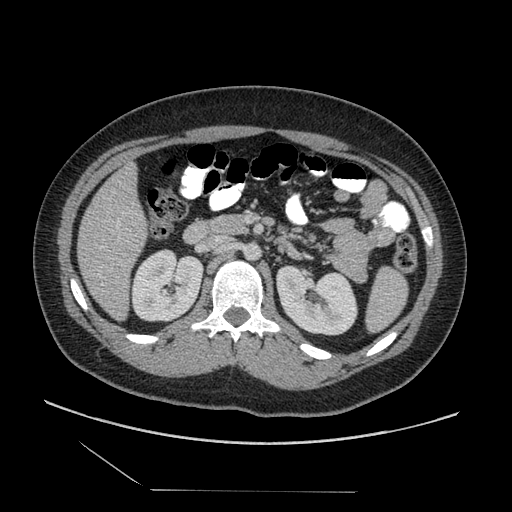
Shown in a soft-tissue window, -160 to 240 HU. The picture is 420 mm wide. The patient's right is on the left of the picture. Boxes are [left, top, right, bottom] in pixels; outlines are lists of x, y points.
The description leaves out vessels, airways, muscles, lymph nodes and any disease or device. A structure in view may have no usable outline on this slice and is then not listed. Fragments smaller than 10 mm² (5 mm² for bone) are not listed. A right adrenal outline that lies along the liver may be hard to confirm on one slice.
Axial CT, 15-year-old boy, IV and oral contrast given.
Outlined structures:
- Liver: outline 129,161 134,161 137,167 136,199 147,223 147,238 131,269 127,313 123,319 116,319 92,297 84,283 78,262 77,240 89,202 102,185
- Right kidney: outline 162,249 170,250 176,263 185,256 198,260 202,265 201,281 193,303 184,313 170,320 146,320 139,317 134,309 132,286 140,265 150,255
- Large intestine: outline 169,156 176,156 178,159 177,170 170,182 171,189 188,204 189,211 183,219 175,222 174,230 167,238 157,239 150,233 150,219 144,199 144,191 146,187 156,184 159,181 162,164; [392, 232, 417, 273]
- Small intestine: outline 274,141 300,146 327,159 332,166 338,161 360,164 373,177 378,176 387,183 390,201 401,202 408,209 408,226 398,231 388,244 368,254 368,279 365,283 358,283 322,258 331,249 335,236 322,229 319,223 350,217 355,218 361,231 371,227 368,220 357,215 360,197 352,194 346,201 337,202 333,197 336,188 328,182 326,175 319,178 303,174 295,183 311,222 309,224 295,223 285,216 283,207 287,188 279,184 277,176 260,181 250,179 241,199 218,211 210,210 203,196 188,200 179,192 178,181 190,144 210,142 235,155 251,155
- Duodenum: [182, 220, 210, 244]; outline 276,237 283,237 291,241 296,246 300,255 300,259 290,257 287,254 285,248 281,244 275,243 272,240
- Pancreas: [208, 214, 247, 233]
- Spinal canal: [225, 308, 247, 326]
- Left kidney: outline 285,266 295,266 314,284 329,273 344,276 351,286 357,307 355,319 350,327 339,334 314,333 292,319 282,306 277,285 277,273
- Spleen: [365, 266, 408, 333]
- Bones: outline 72,280 75,281 81,291 87,307 85,309 78,302 73,294 71,288; [127, 334, 157, 344]; outline 235,261 248,264 256,271 262,290 260,312 267,320 278,326 277,331 264,330 260,335 256,331 243,330 234,340 229,330 217,330 210,336 212,330 208,327 192,328 193,324 202,322 213,311 212,288 220,268 with a hole 230,305 241,305 250,314 250,318 237,328 222,317; outline 302,344 308,344 315,348 323,350 327,352 330,356 324,359 318,359 316,357 313,357 306,353 300,347; outline 393,332 395,333 395,337 388,345 375,353 370,355 367,354 368,351 375,344; [422, 227, 431, 244]
- Skin surface: outline 252,85 282,86 327,94 372,110 396,124 418,143 435,165 453,199 463,229 467,254 465,285 455,320 444,342 405,385 341,415 313,419 258,417 233,409 207,411 129,395 83,371 64,355 50,332 38,299 32,266 36,222 48,188 70,156 101,128 149,102 206,88